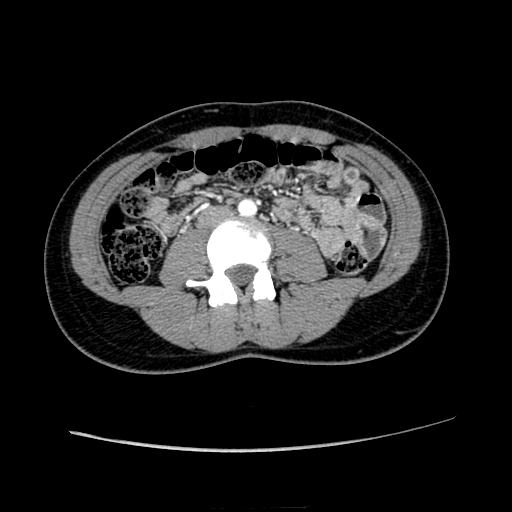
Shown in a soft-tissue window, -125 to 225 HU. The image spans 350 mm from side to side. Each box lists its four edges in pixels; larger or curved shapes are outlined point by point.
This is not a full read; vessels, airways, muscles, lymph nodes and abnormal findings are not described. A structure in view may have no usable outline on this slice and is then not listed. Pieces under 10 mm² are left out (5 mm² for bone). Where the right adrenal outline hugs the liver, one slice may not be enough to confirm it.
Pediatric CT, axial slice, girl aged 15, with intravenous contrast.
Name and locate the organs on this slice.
- Large intestine: outline (112, 208) (118, 209) (129, 224) (133, 225) (148, 220) (154, 223) (163, 234) (164, 241) (161, 252) (149, 261) (149, 274) (141, 282) (124, 283) (117, 280) (110, 272) (108, 257) (100, 242) (100, 229) (106, 213); left=335, top=239, right=368, bottom=275
- Small intestine: outline (248, 132) (318, 146) (337, 155) (346, 165) (357, 168) (370, 189) (381, 198) (386, 213) (384, 226) (387, 236) (378, 254) (370, 258) (356, 241) (346, 237) (327, 259) (317, 241) (299, 225) (282, 221) (273, 213) (271, 206) (275, 198) (288, 196) (299, 200) (307, 182) (321, 195) (343, 199) (351, 192) (345, 182) (332, 188) (327, 185) (325, 174) (293, 166) (286, 169) (280, 186) (266, 182) (254, 187) (241, 187) (220, 172) (208, 177) (204, 184) (185, 191) (175, 192) (174, 184) (165, 191) (153, 193) (153, 196) (168, 199) (167, 211) (170, 214) (177, 214) (197, 196) (208, 199) (185, 215) (173, 236) (168, 236) (151, 219) (130, 217) (122, 209) (120, 194) (146, 168) (179, 152); left=223, top=188, right=243, bottom=198
- Bones: outline (231, 220) (240, 222) (241, 228) (249, 230) (252, 237) (256, 236) (255, 232) (260, 232) (267, 240) (270, 252) (265, 264) (270, 272) (275, 292) (271, 300) (266, 297) (254, 299) (253, 279) (258, 268) (247, 263) (237, 263) (224, 270) (236, 293) (237, 300) (233, 304) (212, 306) (208, 301) (210, 293) (206, 286) (186, 284) (188, 280) (202, 282) (212, 276) (213, 268) (207, 254) (208, 240) (217, 229)
- Skin surface: outline (276, 100) (312, 102) (352, 116) (396, 145) (424, 174) (443, 212) (449, 241) (447, 284) (430, 323) (410, 343) (392, 353) (343, 365) (312, 365) (245, 357) (192, 371) (148, 374) (110, 367) (80, 351) (56, 322) (44, 279) (44, 246) (48, 227) (68, 186) (115, 142) (165, 114) (210, 102)